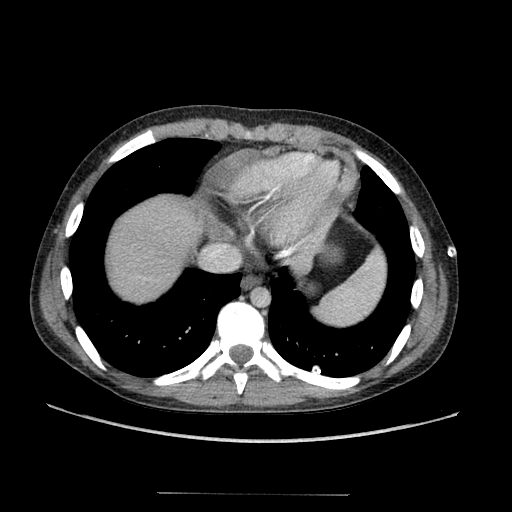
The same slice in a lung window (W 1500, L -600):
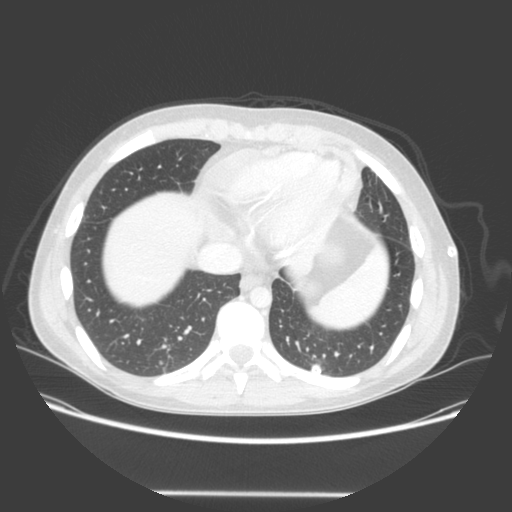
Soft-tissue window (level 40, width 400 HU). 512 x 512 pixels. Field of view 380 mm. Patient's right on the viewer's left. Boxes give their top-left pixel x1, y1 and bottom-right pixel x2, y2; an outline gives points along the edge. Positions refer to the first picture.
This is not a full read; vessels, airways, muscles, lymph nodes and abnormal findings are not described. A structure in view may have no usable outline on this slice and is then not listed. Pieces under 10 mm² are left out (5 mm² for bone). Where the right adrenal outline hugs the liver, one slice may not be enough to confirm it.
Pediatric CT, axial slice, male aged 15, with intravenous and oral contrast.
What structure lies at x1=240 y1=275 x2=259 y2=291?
Esophagus.
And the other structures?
Right lung: outline [172, 138, 210, 140, 219, 148, 203, 164, 189, 193, 158, 191, 136, 201, 111, 221, 101, 257, 105, 283, 119, 302, 136, 308, 160, 300, 187, 270, 239, 274, 239, 294, 220, 307, 207, 346, 192, 361, 159, 375, 135, 375, 104, 358, 79, 321, 74, 309, 70, 247, 98, 181, 117, 162, 137, 150]
Liver: outline [157, 196, 172, 196, 190, 202, 211, 230, 201, 236, 176, 279, 165, 291, 148, 301, 135, 302, 111, 286, 106, 271, 106, 249, 115, 222, 132, 208]
Heart: outline [294, 151, 337, 158, 342, 165, 341, 177, 328, 209, 315, 226, 295, 243, 277, 247, 267, 239, 273, 214, 271, 200, 259, 195, 232, 201, 224, 190, 242, 170, 255, 162]
Spinal canal: x1=227 y1=344 x2=254 y2=364
Left lung: outline [365, 167, 391, 191, 401, 207, 415, 270, 407, 316, 385, 354, 358, 373, 338, 377, 323, 373, 318, 363, 313, 363, 309, 369, 299, 367, 278, 352, 268, 329, 272, 282, 280, 277, 283, 269, 309, 317, 324, 328, 347, 330, 365, 322, 376, 311, 388, 287, 389, 264, 388, 253, 378, 234, 355, 215]
Stomach: x1=298 y1=278 x2=318 y2=295; x1=319 y1=242 x2=345 y2=266
Spleen: outline [376, 244, 381, 246, 386, 262, 385, 283, 376, 305, 364, 318, 348, 326, 333, 326, 319, 321, 311, 309, 318, 304, 322, 297, 355, 272]
Bones: x1=60 y1=268 x2=71 y2=298; outline [79, 204, 81, 204, 82, 210, 81, 217, 77, 227, 71, 234, 66, 235, 66, 226, 69, 217, 75, 207]; outline [78, 327, 84, 332, 94, 347, 99, 356, 99, 360, 104, 368, 96, 364, 82, 347, 76, 335, 76, 328]; outline [148, 131, 152, 133, 154, 140, 153, 142, 139, 147, 117, 160, 110, 160, 110, 158, 122, 146]; outline [234, 302, 244, 303, 260, 315, 263, 333, 259, 340, 269, 344, 290, 365, 329, 378, 357, 378, 358, 381, 348, 388, 330, 389, 308, 383, 295, 372, 285, 375, 279, 366, 279, 380, 275, 380, 257, 364, 244, 365, 252, 358, 253, 349, 244, 343, 238, 343, 228, 350, 233, 363, 224, 362, 212, 375, 204, 378, 202, 371, 223, 353, 221, 350, 216, 352, 194, 377, 173, 384, 158, 385, 155, 382, 158, 378, 189, 365, 212, 342, 221, 339, 218, 317, 227, 305]; x1=234 y1=373 x2=247 y2=393; outline [357, 152, 362, 152, 384, 167, 396, 181, 400, 190, 397, 193, 393, 191, 380, 176, 358, 156]; outline [408, 325, 410, 328, 408, 338, 396, 356, 391, 361, 387, 362, 397, 338, 402, 330]; x1=410 y1=227 x2=424 y2=256; x1=411 y1=280 x2=422 y2=307
Skin surface: outline [197, 104, 237, 109, 287, 108, 335, 116, 374, 133, 409, 163, 437, 209, 453, 243, 457, 261, 457, 309, 453, 328, 442, 353, 428, 369, 378, 397, 340, 409, 313, 413, 212, 415, 164, 411, 125, 401, 78, 374, 44, 344, 32, 321, 30, 285, 42, 237, 68, 180, 93, 148, 126, 123, 157, 110]